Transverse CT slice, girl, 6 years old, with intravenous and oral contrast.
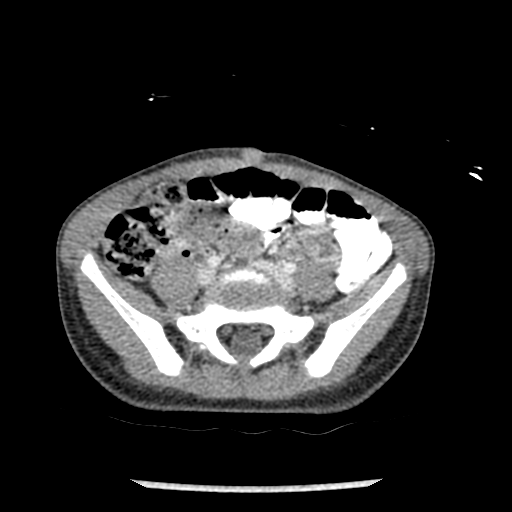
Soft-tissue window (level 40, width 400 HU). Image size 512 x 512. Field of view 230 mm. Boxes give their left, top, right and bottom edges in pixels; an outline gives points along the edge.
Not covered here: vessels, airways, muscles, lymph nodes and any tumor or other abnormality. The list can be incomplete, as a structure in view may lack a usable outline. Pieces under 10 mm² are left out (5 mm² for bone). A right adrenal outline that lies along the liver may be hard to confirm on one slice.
Outlined structures:
[{"structure": "small intestine", "location": ["outline (240, 168) (269, 170) (347, 194) (369, 211) (390, 237) (392, 259) (354, 294) (344, 299) (334, 290) (340, 272) (340, 247) (326, 235) (308, 231) (298, 234) (294, 241) (296, 260) (268, 260) (255, 255) (178, 260) (173, 253) (171, 224) (191, 204) (190, 181) (196, 176) (223, 174)"]},
{"structure": "large intestine", "location": ["outline (172, 183) (184, 184) (190, 198) (189, 206) (175, 215) (170, 224) (173, 249) (148, 280) (133, 282) (120, 277) (105, 264) (102, 257) (101, 236) (105, 227) (117, 212) (144, 191) (157, 184)", "outline (298, 232) (308, 232) (311, 234) (324, 235) (330, 237) (338, 246) (341, 252) (340, 257) (335, 260) (309, 261) (303, 254) (297, 252) (294, 248) (295, 235)"]},
{"structure": "skeleton", "location": ["outline (88, 254) (92, 256) (108, 284) (123, 300) (140, 313) (155, 320) (161, 326) (167, 341) (183, 362) (176, 375) (168, 375) (158, 369) (144, 343) (106, 296) (82, 271) (82, 262)", "outline (212, 304) (237, 312) (279, 306) (292, 316) (310, 317) (313, 325) (300, 340) (287, 341) (271, 359) (253, 366) (250, 360) (270, 342) (274, 336) (274, 328) (265, 322) (223, 323) (216, 328) (215, 334) (220, 344) (235, 360) (227, 362) (217, 357) (203, 342) (189, 339) (177, 325) (177, 319) (180, 316) (197, 315)", "left=226, top=270, right=262, bottom=281", "outline (397, 264) (403, 267) (406, 278) (362, 324) (340, 352) (331, 369) (319, 377) (311, 375) (305, 362) (322, 343) (329, 326) (361, 307) (385, 283)"]},
{"structure": "outer skin contour", "location": ["outline (213, 147) (245, 147) (307, 160) (392, 200) (414, 215) (427, 230) (433, 245) (434, 261) (427, 310) (419, 336) (394, 374) (355, 407) (331, 414) (142, 409) (120, 400) (105, 389) (88, 372) (72, 348) (61, 318) (56, 279) (56, 246) (68, 216) (88, 197) (121, 178) (168, 158)"]}]